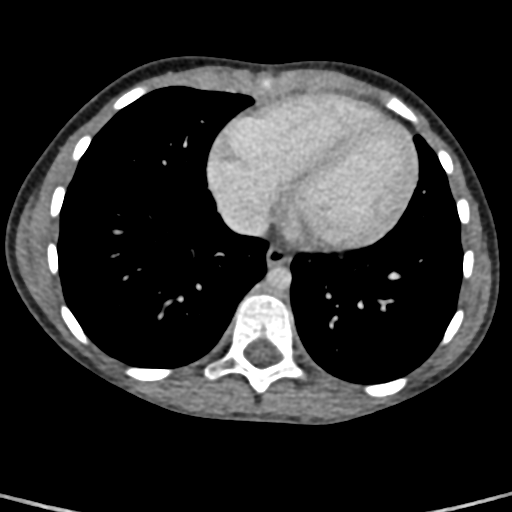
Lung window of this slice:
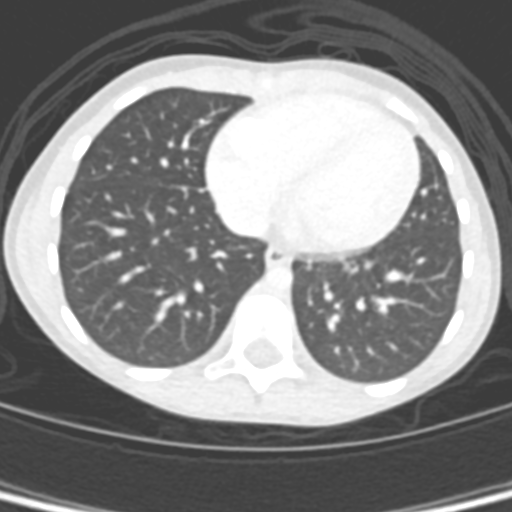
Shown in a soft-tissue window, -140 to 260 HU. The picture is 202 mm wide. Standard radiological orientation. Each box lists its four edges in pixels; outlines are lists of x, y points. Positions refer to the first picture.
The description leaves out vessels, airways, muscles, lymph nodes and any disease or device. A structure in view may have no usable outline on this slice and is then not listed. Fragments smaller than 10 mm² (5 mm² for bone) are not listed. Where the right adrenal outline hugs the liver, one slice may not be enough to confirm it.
Axial CT, female aged 7, contrast given.
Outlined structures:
The spinal canal is at left=247, top=340, right=274, bottom=366. The right lung is at outline (172, 87) (239, 94) (251, 99) (220, 127) (213, 138) (205, 159) (205, 188) (216, 213) (228, 229) (239, 236) (258, 238) (267, 244) (263, 256) (265, 271) (237, 302) (219, 338) (206, 352) (174, 367) (143, 367) (127, 363) (97, 345) (69, 307) (58, 262) (60, 213) (80, 160) (96, 135) (133, 102) (155, 90) with a hole (178, 293) (184, 295) (184, 302) (172, 304) (158, 322) (155, 314) (161, 303). The left lung is at outline (416, 137) (422, 138) (436, 156) (459, 221) (461, 279) (455, 310) (432, 351) (410, 371) (386, 381) (351, 381) (325, 369) (306, 348) (292, 307) (292, 263) (296, 258) (304, 259) (309, 265) (315, 260) (343, 262) (346, 257) (373, 246) (397, 226) (420, 181) with a hole (393, 269) (411, 277) (389, 282) (385, 275) with a hole (375, 297) (393, 297) (397, 301) (390, 304) (383, 314) (377, 309). The heart is at outline (304, 93) (333, 93) (368, 102) (396, 121) (411, 140) (416, 156) (413, 188) (398, 217) (374, 241) (334, 250) (284, 244) (242, 225) (214, 195) (208, 164) (214, 143) (225, 127) (259, 102). Esophagus at left=266, top=248, right=288, bottom=263. The bones are at left=47, top=244, right=57, bottom=272; left=51, top=187, right=64, bottom=216; left=61, top=307, right=86, bottom=342; left=73, top=136, right=90, bottom=159; left=114, top=88, right=144, bottom=108; left=127, top=368, right=169, bottom=380; outline (262, 295) (277, 299) (288, 312) (291, 359) (301, 374) (295, 377) (279, 377) (261, 392) (239, 372) (231, 371) (208, 378) (205, 375) (207, 367) (213, 362) (221, 361) (232, 346) (241, 305) (252, 296) with a hole (259, 335) (265, 335) (283, 354) (284, 358) (279, 363) (258, 369) (244, 358) (243, 349); left=366, top=379, right=405, bottom=396; left=387, top=98, right=416, bottom=121; left=439, top=151, right=452, bottom=173; left=444, top=311, right=463, bottom=342; left=457, top=199, right=469, bottom=223; left=463, top=251, right=473, bottom=277. Skin surface: outline (178, 56) (213, 56) (257, 63) (300, 60) (347, 62) (370, 68) (400, 82) (437, 115) (461, 147) (481, 185) (495, 226) (499, 250) (499, 289) (491, 322) (477, 348) (452, 373) (398, 403) (337, 423) (294, 425) (208, 419) (171, 411) (129, 393) (77, 361) (42, 328) (18, 294) (6, 262) (6, 225) (16, 195) (52, 139) (87, 102) (128, 72) (151, 62).